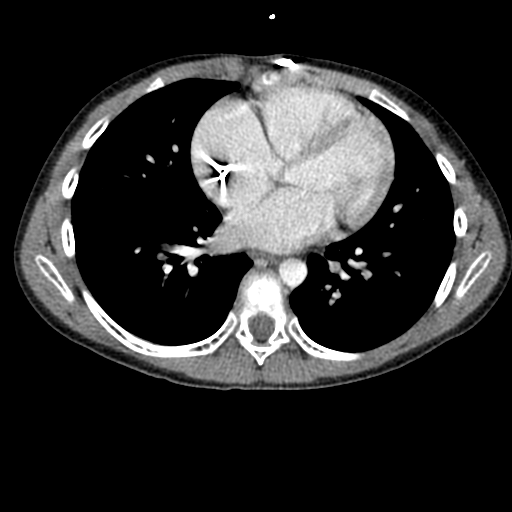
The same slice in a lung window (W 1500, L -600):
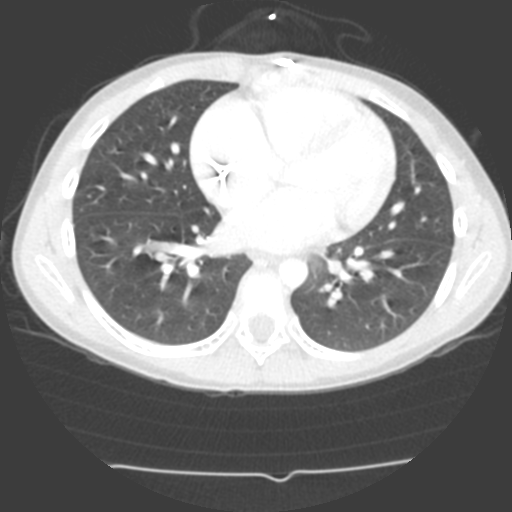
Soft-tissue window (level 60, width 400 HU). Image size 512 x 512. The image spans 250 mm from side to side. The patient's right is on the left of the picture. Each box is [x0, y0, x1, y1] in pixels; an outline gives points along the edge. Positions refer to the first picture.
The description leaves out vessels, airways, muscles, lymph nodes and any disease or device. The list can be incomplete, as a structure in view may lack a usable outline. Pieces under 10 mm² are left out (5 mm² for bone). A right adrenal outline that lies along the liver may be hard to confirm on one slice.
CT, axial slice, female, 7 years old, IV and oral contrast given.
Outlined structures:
Right lung: outline 192,77 235,81 239,88 217,100 204,112 190,143 193,174 202,191 219,210 221,221 211,235 200,237 197,245 179,244 172,251 183,259 191,275 198,271 194,262 203,254 243,252 252,265 241,279 233,305 216,331 192,343 163,345 139,337 118,324 85,285 75,261 76,243 70,205 86,154 109,123 143,95; 74.0 cm²
Heart: outline 256,86 305,86 340,91 356,99 383,124 392,145 394,172 383,200 361,227 328,243 287,252 253,249 235,235 219,208 198,183 191,164 191,145 198,122 215,103 233,92; 64.0 cm²
Spinal canal: [248, 315, 274, 338]
Esophagus: [252, 252, 277, 271]
Left lung: outline 363,100 369,100 407,122 433,156 449,187 455,242 433,299 411,326 371,349 341,351 322,345 306,334 290,305 290,295 308,275 310,258 313,255 322,257 330,244 362,228 375,215 394,180 396,159 392,138 384,123 with a hole 350,257 366,261 372,276 365,280 351,268 347,264 with a hole 328,259 337,260 350,278 344,281 333,274 328,269 with a hole 336,289 341,296 331,305 328,300; 47.6 cm²
Bones: outline 37,256 42,256 51,262 71,292 73,296 71,300 68,300 62,294 61,291 53,284 52,281 41,272 38,268 39,262 36,259; [61, 170, 77, 197]; [61, 220, 74, 255]; [82, 118, 107, 147]; outline 84,293 87,293 102,310 125,331 140,341 157,346 184,346 200,342 213,335 224,324 230,313 233,313 237,318 237,323 224,340 211,352 206,354 183,357 147,355 133,350 112,335 90,311; [147, 78, 163, 91]; outline 262,279 266,282 270,279 272,281 279,281 280,303 286,316 284,333 288,340 281,343 260,364 244,347 236,334 240,326 240,315 248,308 250,303 247,291 255,280 with a hole 259,309 267,312 275,319 275,329 268,340 271,344 270,346 259,347 251,343 252,336 248,329 247,319; [266, 72, 279, 80]; outline 293,318 296,318 301,330 315,343 325,348 335,350 338,352 352,354 354,356 346,360 332,360 310,354 298,343 289,331 288,325; outline 372,90 376,90 388,100 396,104 401,110 405,112 408,118 406,119 402,117 380,103 371,99 370,94; [436, 154, 455, 182]; [436, 264, 455, 305]; [454, 208, 467, 235]; outline 482,253 489,255 490,260 483,272 472,282 470,287 462,296 459,297 456,294 459,286 466,276 472,263
Skin surface: outline 200,53 277,54 341,62 394,80 435,108 466,144 510,219 510,285 483,318 467,331 402,367 353,383 303,390 207,389 180,385 115,363 52,328 26,298 14,267 14,243 20,218 46,158 73,117 104,88 155,62